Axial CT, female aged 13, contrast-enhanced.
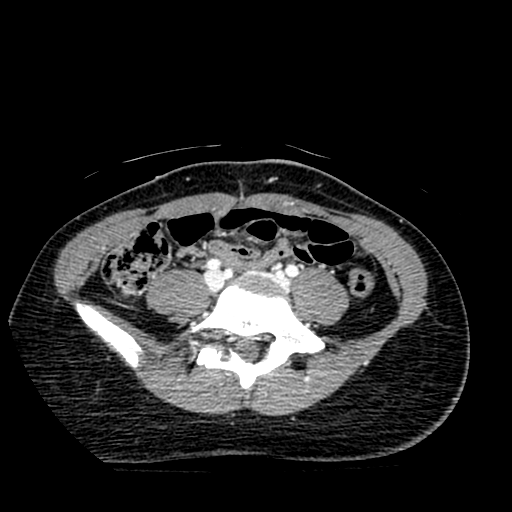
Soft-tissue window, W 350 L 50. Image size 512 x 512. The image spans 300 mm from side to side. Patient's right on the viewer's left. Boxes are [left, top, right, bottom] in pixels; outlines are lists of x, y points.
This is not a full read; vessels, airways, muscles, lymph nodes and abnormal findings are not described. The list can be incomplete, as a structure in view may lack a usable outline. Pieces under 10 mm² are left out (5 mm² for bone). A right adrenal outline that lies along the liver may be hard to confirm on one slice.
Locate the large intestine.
Outline 149,221 161,223 163,234 172,253 172,261 167,269 150,279 140,299 128,299 120,296 105,284 101,274 101,262 111,249; outline 357,265 361,265 370,270 375,277 375,285 373,290 367,298 362,300 355,299 350,294 348,288 349,274; about 15.2 cm² on this slice.
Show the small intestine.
Outline 235,206 266,208 332,222 353,236 355,253 349,260 334,266 319,261 309,265 288,257 263,268 243,269 238,273 230,265 222,267 221,259 208,252 210,240 228,241 264,252 277,240 261,243 237,230 217,228 194,243 205,251 205,256 174,256 164,233 164,218 with a hole 280,233 305,234 308,237 301,243 292,244 284,238 278,239; about 28.1 cm² on this slice.
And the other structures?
Skeleton: outline 77,304 88,306 95,310 108,321 133,338 141,350 136,352 138,360 135,366 128,362 119,351 84,321 77,309; outline 229,288 283,298 295,317 321,340 323,347 314,352 291,353 283,363 257,376 248,388 240,384 239,376 231,370 207,368 198,364 198,355 204,347 221,352 220,360 223,362 230,359 231,351 246,363 257,364 266,359 276,339 271,332 245,336 227,333 219,327 192,330 218,306 222,294
Outer skin contour: outline 264,158 301,162 337,177 406,218 434,244 459,287 469,321 469,370 461,396 450,415 428,437 412,447 381,458 371,467 315,469 306,463 284,459 231,454 173,461 163,471 118,470 83,445 40,394 10,328 9,314 14,299 44,243 81,212 180,166 209,160 256,161